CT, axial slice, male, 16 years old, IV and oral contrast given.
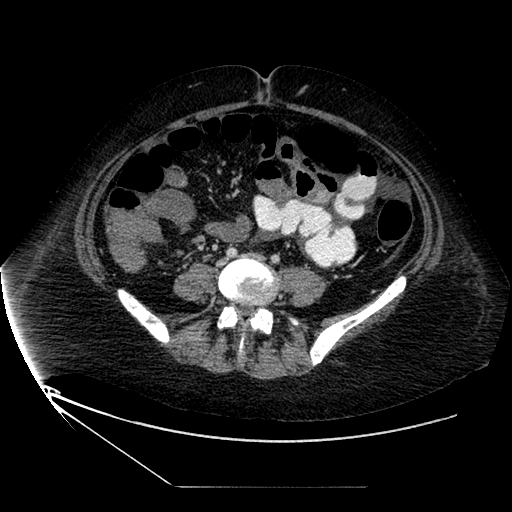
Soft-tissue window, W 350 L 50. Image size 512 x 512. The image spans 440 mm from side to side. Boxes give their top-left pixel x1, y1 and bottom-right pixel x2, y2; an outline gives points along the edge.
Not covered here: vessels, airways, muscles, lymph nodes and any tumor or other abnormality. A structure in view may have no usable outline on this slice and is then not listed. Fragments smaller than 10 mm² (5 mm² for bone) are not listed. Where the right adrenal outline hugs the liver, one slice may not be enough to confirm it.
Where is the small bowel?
Outline [229, 113, 266, 113, 273, 116, 279, 131, 293, 138, 298, 151, 312, 165, 336, 177, 344, 178, 353, 173, 363, 149, 375, 157, 378, 165, 375, 194, 369, 211, 351, 224, 357, 237, 357, 248, 349, 261, 321, 268, 306, 256, 297, 234, 284, 237, 257, 227, 252, 195, 255, 192, 253, 172, 260, 148, 249, 136, 239, 144, 229, 145, 220, 135, 205, 134, 194, 150, 175, 150, 172, 154, 174, 163, 187, 176, 184, 190, 193, 200, 193, 222, 187, 228, 180, 228, 160, 219, 164, 241, 151, 245, 143, 240, 141, 230, 149, 202, 168, 180, 163, 166, 150, 155, 150, 144, 160, 140, 169, 129, 196, 125, 212, 115]; x1=203 y1=212 x2=252 y2=242.
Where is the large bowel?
Outline [156, 144, 166, 146, 170, 153, 170, 164, 162, 171, 164, 182, 147, 200, 139, 225, 139, 238, 145, 259, 142, 267, 131, 273, 121, 269, 110, 255, 104, 219, 105, 202, 124, 162, 136, 152, 146, 151]; x1=296 y1=122 x2=358 y2=175; x1=376 y1=172 x2=413 y2=247.
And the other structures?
- Bone: outline [119, 290, 123, 290, 133, 297, 165, 325, 169, 337, 169, 339, 166, 342, 160, 341, 156, 338, 124, 306, 118, 295]; outline [242, 256, 253, 259, 263, 264, 271, 272, 273, 280, 270, 283, 264, 285, 263, 281, 259, 277, 247, 275, 235, 284, 235, 293, 230, 297, 226, 297, 219, 289, 219, 277, 229, 264]; x1=218 y1=306 x2=238 y2=328; x1=249 y1=308 x2=272 y2=333; outline [401, 276, 405, 278, 405, 286, 402, 291, 363, 321, 349, 328, 323, 356, 321, 361, 316, 364, 312, 363, 310, 351, 321, 332, 333, 323, 346, 317, 355, 315, 373, 303, 393, 282]
- Body surface (skin): outline [225, 64, 246, 66, 261, 74, 279, 66, 297, 64, 346, 76, 394, 104, 429, 139, 509, 281, 509, 295, 499, 333, 482, 368, 435, 393, 399, 407, 324, 423, 283, 423, 180, 411, 81, 375, 35, 379, 16, 342, 2, 301, 1, 262, 36, 222, 87, 144, 115, 114, 141, 94, 171, 78]